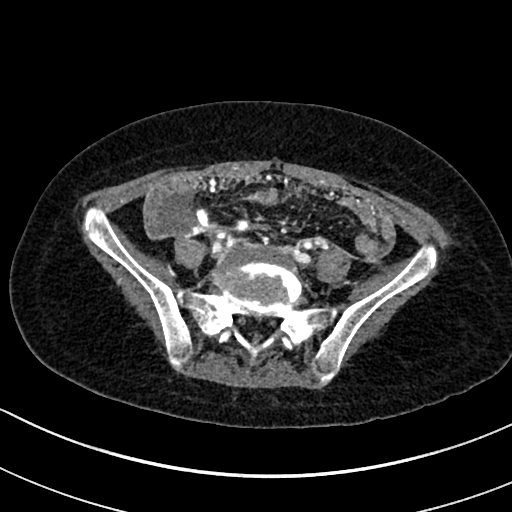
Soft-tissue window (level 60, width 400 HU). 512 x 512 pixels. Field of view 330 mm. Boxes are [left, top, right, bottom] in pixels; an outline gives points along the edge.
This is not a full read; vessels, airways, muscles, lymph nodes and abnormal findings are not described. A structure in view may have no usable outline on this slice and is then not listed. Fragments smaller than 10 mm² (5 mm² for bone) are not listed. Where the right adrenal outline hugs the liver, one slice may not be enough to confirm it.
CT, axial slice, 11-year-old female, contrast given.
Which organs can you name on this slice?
Small intestine and large intestine.
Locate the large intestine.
At [247, 188, 278, 204]; [355, 235, 378, 255].
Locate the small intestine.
At [196, 208, 217, 227]; [235, 218, 248, 232].
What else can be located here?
- Skeleton: outline 91,209 103,213 112,231 129,255 171,290 179,314 195,348 195,353 190,359 179,364 168,359 162,323 150,293 125,266 97,245 85,230 86,216; outline 251,263 276,265 291,272 301,286 298,297 290,303 291,309 300,312 327,307 335,311 333,321 325,325 319,324 305,339 294,343 280,328 283,317 275,315 273,311 260,313 245,306 242,308 246,313 236,312 231,315 230,326 214,334 203,331 192,312 181,305 181,298 178,297 180,292 221,296 226,290 239,300 251,302 255,300 266,307 274,303 280,302 285,305 289,302 287,288 283,285 281,276 278,274 270,276 262,272 250,277 250,274 241,268; [220, 332, 228, 341]; [235, 332, 250, 348]; [263, 338, 273, 347]; [283, 338, 291, 348]; outline 429,247 435,251 435,263 426,276 382,302 362,322 352,336 341,358 339,370 330,378 322,380 314,368 314,359 320,351 322,343 332,333 345,310 389,283 422,249
- Outer skin contour: outline 229,100 298,102 354,112 403,131 448,162 481,198 510,247 510,363 469,391 403,417 356,427 303,429 250,429 185,421 106,399 47,368 27,346 18,329 10,304 9,277 18,242 48,184 76,155 127,124 175,108